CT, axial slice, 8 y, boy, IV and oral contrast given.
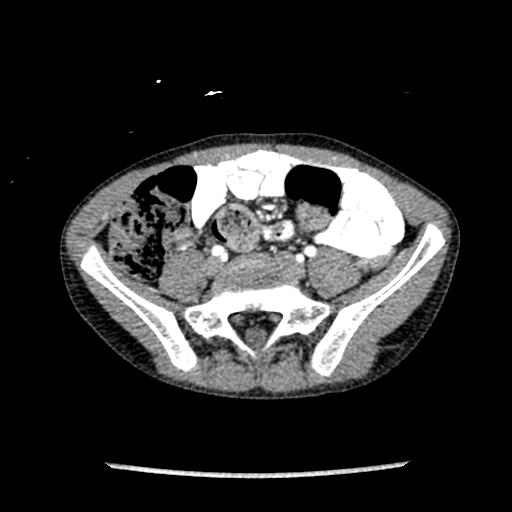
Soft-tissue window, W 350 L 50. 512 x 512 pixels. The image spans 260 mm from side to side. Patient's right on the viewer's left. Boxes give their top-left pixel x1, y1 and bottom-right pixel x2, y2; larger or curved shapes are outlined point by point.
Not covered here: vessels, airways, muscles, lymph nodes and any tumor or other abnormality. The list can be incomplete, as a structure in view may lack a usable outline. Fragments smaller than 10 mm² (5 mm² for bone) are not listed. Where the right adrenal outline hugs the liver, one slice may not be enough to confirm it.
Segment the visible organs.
| Organ or tissue | Where |
|---|---|
| Large intestine | outline [171, 166, 193, 169, 190, 225, 195, 240, 171, 252, 157, 279, 148, 282, 112, 264, 108, 251, 109, 223, 116, 207, 137, 184]; outline [231, 203, 243, 204, 249, 209, 254, 218, 257, 228, 257, 240, 253, 249, 248, 253, 241, 253, 227, 247, 215, 240, 209, 232, 210, 222, 215, 211, 221, 206]; outline [299, 165, 327, 169, 334, 173, 341, 182, 339, 201, 333, 215, 321, 228, 314, 231, 300, 228, 294, 216, 292, 204, 284, 195, 286, 173, 292, 167]; outline [382, 253, 390, 253, 392, 255, 391, 261, 388, 264, 373, 269, 362, 269, 360, 267, 359, 263, 361, 260]; 32.3 cm² |
| Small intestine | outline [256, 149, 296, 158, 301, 162, 287, 167, 280, 189, 280, 195, 288, 205, 285, 215, 295, 227, 292, 237, 276, 243, 265, 241, 255, 210, 241, 197, 229, 198, 217, 204, 204, 226, 197, 230, 193, 223, 199, 184, 196, 165, 222, 164]; outline [332, 166, 369, 174, 385, 189, 404, 221, 403, 235, 396, 245, 361, 255, 317, 243, 312, 239, 335, 221, 345, 194, 345, 186, 330, 168]; 27.3 cm² |
| Bones | outline [92, 246, 95, 247, 105, 265, 121, 283, 150, 303, 172, 313, 179, 330, 195, 356, 195, 363, 192, 367, 184, 370, 173, 364, 157, 335, 143, 319, 82, 268, 82, 260]; outline [284, 285, 296, 288, 310, 300, 328, 306, 329, 311, 308, 333, 295, 331, 281, 334, 269, 343, 283, 315, 278, 311, 263, 309, 260, 303, 258, 305, 247, 303, 243, 309, 231, 312, 227, 316, 227, 321, 237, 338, 252, 352, 243, 349, 225, 335, 214, 334, 205, 337, 195, 330, 185, 315, 188, 308, 205, 304, 225, 292, 272, 290]; outline [429, 224, 441, 233, 444, 240, 443, 245, 362, 320, 347, 342, 340, 360, 330, 373, 328, 375, 319, 373, 312, 366, 313, 355, 338, 313, 343, 308, 378, 292, 399, 274, 411, 261] |
| Skin surface | outline [239, 132, 307, 132, 335, 138, 409, 176, 440, 197, 452, 211, 459, 229, 459, 250, 443, 305, 416, 348, 378, 380, 343, 393, 292, 400, 239, 400, 195, 393, 162, 383, 127, 363, 98, 337, 74, 307, 62, 274, 60, 241, 66, 221, 78, 203, 110, 176, 149, 156, 207, 136] |